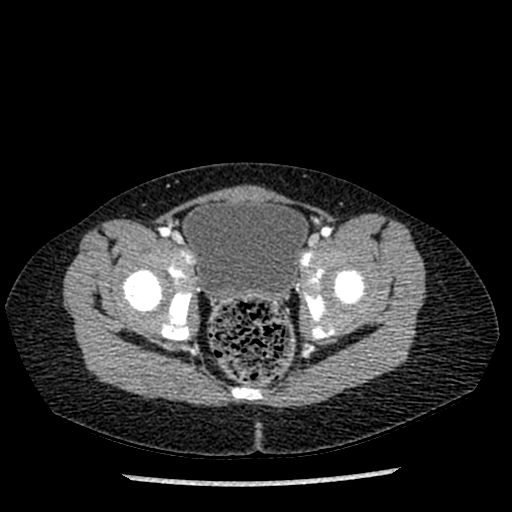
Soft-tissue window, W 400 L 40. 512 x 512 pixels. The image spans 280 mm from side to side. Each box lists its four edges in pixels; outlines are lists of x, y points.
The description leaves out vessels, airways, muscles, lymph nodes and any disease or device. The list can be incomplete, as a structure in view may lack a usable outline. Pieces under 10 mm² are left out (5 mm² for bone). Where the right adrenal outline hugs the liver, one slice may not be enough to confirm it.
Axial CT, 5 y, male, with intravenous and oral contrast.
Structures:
The head of the right femur is at left=125, top=272, right=160, bottom=310. Bladder at outline (230, 202) (276, 204) (291, 208) (305, 218) (307, 232) (297, 257) (294, 281) (286, 293) (278, 296) (251, 292) (214, 295) (203, 289) (196, 256) (184, 233) (183, 223) (186, 216) (199, 206). Rectum at outline (244, 294) (274, 302) (293, 330) (291, 362) (282, 376) (268, 386) (244, 384) (231, 378) (215, 359) (208, 341) (208, 320) (214, 306) (224, 298). Head of the left femur: left=335, top=271, right=363, bottom=302. Remaining bones at left=161, top=294, right=191, bottom=339; left=169, top=267, right=181, bottom=277; left=232, top=388, right=261, bottom=399; left=302, top=253, right=310, bottom=265; left=305, top=296, right=323, bottom=319; left=312, top=327, right=333, bottom=337. The body surface (skin) is at outline (227, 162) (285, 164) (337, 176) (380, 196) (449, 238) (483, 282) (497, 319) (493, 349) (472, 389) (444, 407) (367, 441) (288, 457) (248, 455) (215, 459) (161, 453) (100, 435) (58, 415) (34, 383) (8, 317) (8, 296) (23, 267) (44, 244) (118, 194) (171, 172).